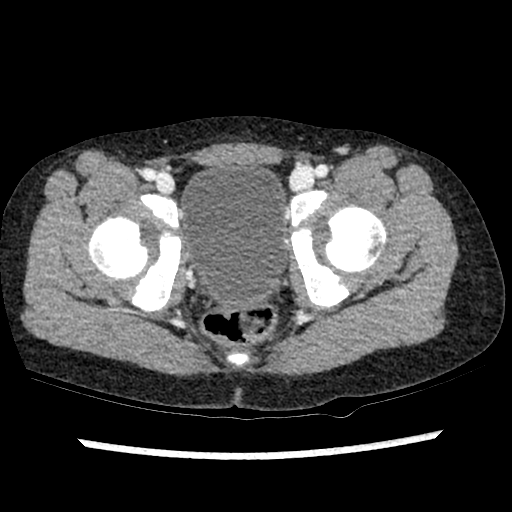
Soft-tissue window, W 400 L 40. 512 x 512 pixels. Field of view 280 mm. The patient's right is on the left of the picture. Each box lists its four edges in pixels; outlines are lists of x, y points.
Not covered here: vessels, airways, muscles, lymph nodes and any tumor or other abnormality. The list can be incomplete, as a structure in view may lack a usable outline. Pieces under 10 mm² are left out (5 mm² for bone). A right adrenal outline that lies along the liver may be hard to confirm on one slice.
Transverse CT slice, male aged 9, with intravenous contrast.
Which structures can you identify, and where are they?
- Head of the right femur: outline (111, 218) (124, 218) (137, 225) (139, 228) (138, 242) (146, 250) (145, 264) (136, 274) (129, 277) (114, 278) (106, 275) (96, 266) (89, 253) (89, 243) (94, 231) (100, 224); area 8.1 cm²
- Bladder: outline (222, 166) (268, 169) (276, 175) (283, 188) (285, 268) (277, 285) (266, 297) (248, 304) (223, 303) (209, 292) (189, 257) (184, 238) (181, 200) (186, 185) (203, 170); area 36.9 cm²
- Rectum: outline (266, 302) (276, 306) (278, 319) (271, 335) (255, 349) (226, 350) (217, 346) (200, 332) (199, 319) (201, 315) (214, 306) (220, 304) (249, 306); area 9.2 cm²
- Head of the left femur: outline (349, 207) (362, 208) (373, 214) (380, 221) (385, 232) (383, 245) (374, 262) (359, 271) (346, 270) (336, 266) (330, 261) (326, 252) (327, 243) (333, 239) (329, 223) (331, 218) (340, 210); area 8.9 cm²
- Remaining bones: outline (165, 233) (171, 236) (177, 236) (180, 240) (181, 246) (178, 269) (171, 287) (170, 296) (165, 304) (159, 309) (145, 310) (135, 305) (132, 302) (132, 297) (136, 292) (136, 286) (139, 281) (158, 260) (160, 255) (160, 238); outline (147, 194) (165, 197) (174, 202) (178, 211) (177, 227) (171, 226) (161, 218) (154, 215) (152, 210) (145, 205) (141, 200) (141, 197); left=228, top=353, right=247, bottom=364; outline (316, 190) (323, 191) (326, 194) (326, 197) (322, 201) (320, 206) (302, 219) (296, 226) (292, 225) (292, 220) (289, 213) (291, 209) (292, 200) (299, 197) (305, 192); outline (303, 228) (310, 231) (312, 238) (311, 248) (316, 261) (320, 265) (329, 268) (338, 276) (338, 283) (342, 284) (348, 291) (348, 294) (336, 304) (330, 306) (318, 305) (310, 299) (307, 293) (303, 276) (291, 244) (292, 234)
- Body surface (skin): outline (220, 116) (262, 116) (373, 132) (425, 152) (446, 165) (475, 202) (501, 269) (505, 306) (499, 329) (491, 343) (457, 369) (413, 387) (377, 396) (338, 399) (297, 411) (164, 407) (98, 393) (32, 370) (18, 349) (1, 298) (1, 214) (20, 180) (42, 159) (90, 138)